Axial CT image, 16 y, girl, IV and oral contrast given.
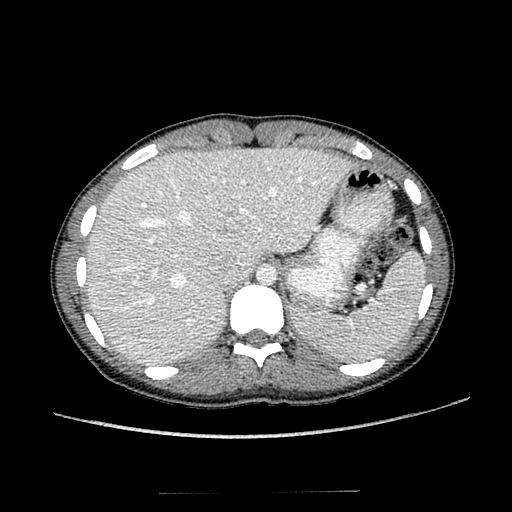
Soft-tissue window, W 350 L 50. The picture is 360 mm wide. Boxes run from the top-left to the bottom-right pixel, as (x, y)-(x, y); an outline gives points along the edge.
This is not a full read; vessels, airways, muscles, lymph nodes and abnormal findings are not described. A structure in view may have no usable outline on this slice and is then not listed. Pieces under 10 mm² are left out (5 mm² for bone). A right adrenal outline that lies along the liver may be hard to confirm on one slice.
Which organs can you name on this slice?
Liver, spinal canal, stomach, spleen and large intestine.
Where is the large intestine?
Outline (397, 219) (405, 220) (411, 228) (411, 241) (372, 278) (366, 282) (355, 283) (354, 280) (361, 267) (368, 241) (375, 234) (387, 229).
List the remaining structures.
Liver: outline (242, 148) (306, 148) (355, 162) (336, 182) (302, 246) (266, 250) (244, 278) (225, 290) (224, 321) (211, 342) (191, 355) (163, 363) (141, 363) (123, 356) (105, 338) (87, 290) (87, 246) (105, 199) (126, 174) (161, 156) (194, 150)
Spinal canal: (247, 329)-(266, 346)
Stomach: outline (359, 164) (373, 166) (386, 179) (393, 197) (391, 218) (365, 240) (343, 303) (333, 310) (304, 306) (284, 288) (279, 258) (296, 254) (309, 244) (342, 178)
Spleen: outline (412, 248) (423, 260) (425, 282) (411, 327) (396, 347) (373, 359) (348, 361) (319, 351) (298, 333) (290, 318) (289, 303) (313, 312) (349, 315) (378, 295) (388, 269)
Skeleton: (76, 257)-(86, 285); (80, 206)-(96, 235); outline (87, 313) (93, 318) (101, 331) (104, 340) (103, 342) (105, 344) (104, 345) (101, 345) (88, 329) (84, 317); outline (151, 144) (155, 145) (155, 148) (157, 150) (157, 153) (155, 155) (149, 157) (131, 168) (124, 169) (124, 162) (132, 154); (145, 366)-(177, 380); (230, 284)-(283, 334); outline (237, 343) (243, 344) (245, 346) (248, 345) (250, 347) (258, 349) (268, 344) (278, 343) (281, 349) (279, 351) (268, 354) (264, 358) (261, 366) (259, 366) (252, 357) (237, 354) (234, 352) (233, 348); (340, 358)-(383, 376); (352, 142)-(371, 159); (404, 179)-(421, 203); outline (429, 284) (432, 287) (432, 296) (428, 308) (424, 316) (421, 318) (419, 317) (418, 312) (419, 304) (423, 290); (419, 227)-(431, 253)
Outer skin contour: outline (224, 113) (246, 116) (293, 114) (348, 126) (398, 156) (427, 185) (447, 222) (455, 269) (451, 295) (439, 329) (423, 356) (406, 373) (359, 395) (328, 403) (253, 403) (202, 409) (143, 397) (113, 383) (76, 345) (60, 318) (50, 284) (54, 244) (72, 203) (102, 169) (148, 134) (184, 120)